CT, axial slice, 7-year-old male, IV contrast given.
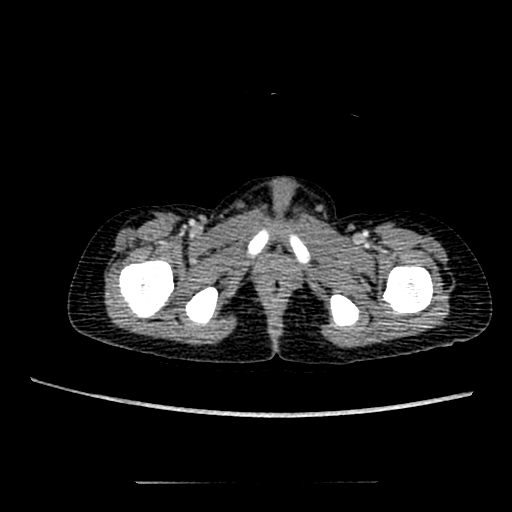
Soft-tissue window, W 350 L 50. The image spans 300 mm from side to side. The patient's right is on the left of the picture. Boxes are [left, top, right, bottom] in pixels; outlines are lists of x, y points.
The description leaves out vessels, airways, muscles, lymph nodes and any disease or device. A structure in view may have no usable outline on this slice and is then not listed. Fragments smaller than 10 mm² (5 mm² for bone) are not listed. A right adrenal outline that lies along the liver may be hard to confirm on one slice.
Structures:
- Upper right femur: outline 152,261 163,261 170,266 173,277 173,289 167,300 155,313 141,317 134,313 121,296 120,274 126,266
- Rectum: outline 273,275 281,275 291,283 289,295 286,301 280,306 268,305 261,298 259,293 258,281 261,278
- Prostate gland: outline 269,253 283,254 287,256 291,260 290,268 284,273 271,273 263,271 260,268 260,263 263,257
- Upper left femur: outline 397,266 419,266 428,272 432,283 432,295 429,303 424,308 412,312 398,312 395,311 384,298 384,292 390,272
- Remaining bones: outline 208,287 214,288 217,292 216,304 211,317 205,323 198,323 190,319 185,309 186,305 197,293; outline 261,231 266,232 267,240 263,247 257,253 252,254 250,253 248,246 254,237; outline 292,236 295,236 306,248 308,253 308,259 305,262 300,261 293,250 290,242; outline 335,294 339,294 347,298 357,308 358,318 352,324 338,325 334,321 330,299
- Body surface (skin): outline 267,176 294,176 307,180 323,189 335,206 346,214 412,211 432,216 449,226 469,247 487,280 491,316 486,327 475,337 446,347 344,365 299,364 279,359 247,365 179,361 113,347 86,337 75,329 67,310 72,277 88,242 106,221 124,210 139,206 211,206 246,182